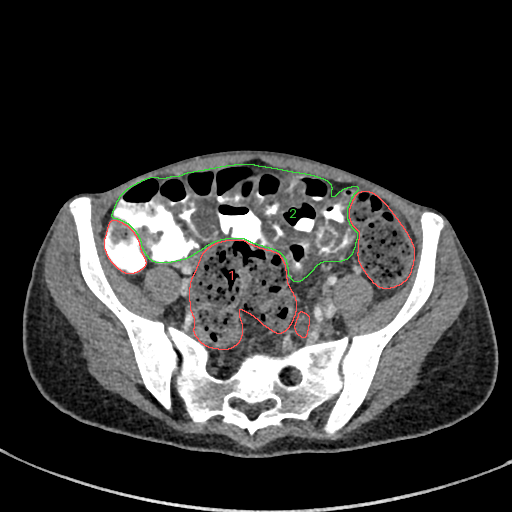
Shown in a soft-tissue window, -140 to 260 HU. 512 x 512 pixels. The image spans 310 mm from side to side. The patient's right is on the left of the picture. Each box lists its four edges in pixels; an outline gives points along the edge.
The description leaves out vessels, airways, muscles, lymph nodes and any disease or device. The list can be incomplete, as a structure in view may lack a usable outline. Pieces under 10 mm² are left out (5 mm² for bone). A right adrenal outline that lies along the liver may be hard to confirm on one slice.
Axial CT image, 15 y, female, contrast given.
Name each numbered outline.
1: large intestine
2: small intestine
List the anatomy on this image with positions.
| Organ or tissue | Where |
|---|---|
| Large intestine | outline (111, 220) (122, 222) (127, 225) (136, 235) (146, 261) (145, 266) (139, 271) (134, 273) (125, 273) (118, 269) (108, 258) (104, 249) (104, 238) (108, 224); outline (225, 240) (244, 240) (278, 253) (295, 296) (296, 311) (289, 327) (276, 333) (240, 309) (242, 335) (239, 342) (231, 348) (218, 349) (204, 345) (194, 334) (189, 287) (202, 253) (211, 245); outline (300, 311) (306, 313) (309, 316) (309, 325) (305, 337) (301, 337) (298, 335) (294, 328) (298, 313); outline (361, 191) (374, 193) (388, 206) (413, 244) (414, 260) (411, 272) (405, 281) (394, 287) (377, 286) (358, 261) (359, 232) (350, 221) (349, 208) (355, 195); 54.9 cm² |
| Small intestine | outline (234, 164) (254, 164) (314, 175) (331, 184) (332, 196) (344, 188) (357, 186) (358, 190) (347, 208) (349, 223) (357, 232) (352, 254) (341, 261) (321, 262) (300, 281) (290, 278) (286, 260) (278, 251) (243, 238) (215, 241) (185, 259) (155, 262) (145, 254) (136, 232) (127, 223) (111, 216) (119, 196) (141, 180); 68.4 cm² |
| Bones | outline (82, 197) (90, 200) (90, 223) (97, 256) (113, 293) (130, 312) (162, 323) (164, 333) (171, 343) (175, 353) (175, 367) (169, 382) (169, 408) (143, 382) (124, 325) (90, 289) (82, 275) (78, 233) (70, 208) (73, 201); outline (425, 212) (437, 215) (443, 224) (436, 246) (432, 289) (420, 308) (383, 347) (364, 398) (341, 427) (332, 433) (326, 430) (342, 386) (312, 408) (305, 419) (284, 417) (279, 424) (258, 428) (251, 434) (247, 428) (225, 422) (221, 414) (210, 416) (203, 422) (193, 419) (179, 391) (178, 379) (182, 375) (184, 356) (170, 335) (170, 327) (203, 347) (207, 353) (206, 372) (221, 381) (235, 375) (248, 358) (257, 355) (282, 360) (308, 345) (346, 337) (347, 344) (337, 365) (342, 383) (343, 360) (354, 336) (385, 327) (395, 318) (410, 294) (421, 257) (421, 218) with a hole (288, 365) (295, 366) (302, 374) (302, 381) (296, 386) (284, 384) (279, 377) (280, 371) with a hole (233, 397) (249, 403) (270, 397) (277, 403) (274, 408) (251, 420) (229, 405) |
| Skin surface | outline (246, 150) (292, 154) (339, 168) (431, 208) (448, 221) (483, 288) (497, 343) (495, 383) (486, 400) (473, 413) (429, 435) (374, 447) (341, 453) (302, 453) (248, 459) (189, 451) (106, 431) (71, 417) (40, 392) (24, 357) (22, 317) (34, 261) (60, 209) (77, 195) (118, 188) (128, 179) (155, 168) (159, 170) (212, 153) |